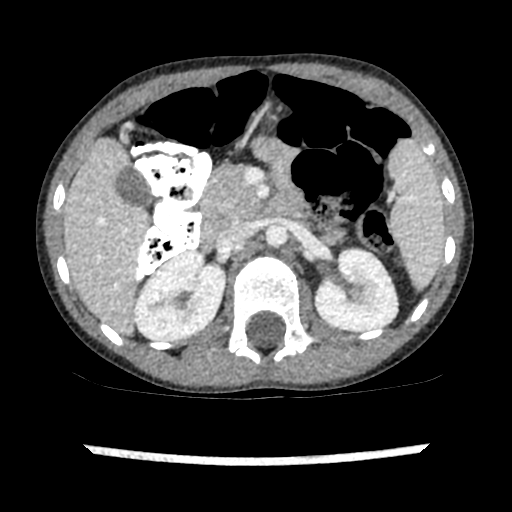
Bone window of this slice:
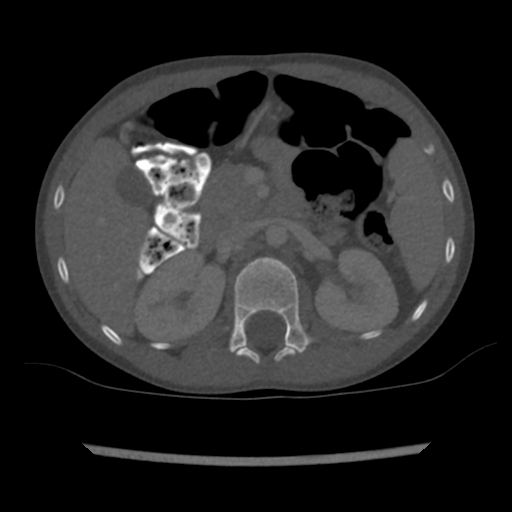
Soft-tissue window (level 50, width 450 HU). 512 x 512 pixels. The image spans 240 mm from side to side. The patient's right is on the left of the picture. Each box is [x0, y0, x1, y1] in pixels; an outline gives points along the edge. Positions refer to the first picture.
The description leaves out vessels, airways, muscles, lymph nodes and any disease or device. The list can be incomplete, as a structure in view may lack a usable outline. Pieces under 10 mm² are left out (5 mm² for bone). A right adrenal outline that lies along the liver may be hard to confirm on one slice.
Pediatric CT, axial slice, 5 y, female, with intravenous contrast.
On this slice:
[{"structure": "liver", "location": ["outline 104,136 115,138 131,160 120,166 113,176 114,195 124,207 144,209 148,215 135,259 131,316 133,336 120,333 87,307 75,288 65,255 66,196 74,175 92,152 94,140"]},
{"structure": "gallbladder", "location": ["[114, 165, 153, 208]"]},
{"structure": "large bowel", "location": ["outline 251,68 268,69 345,88 387,106 410,124 413,135 399,140 387,156 387,183 379,202 387,216 395,249 385,255 373,251 362,244 346,224 331,226 317,234 308,226 301,212 300,197 289,178 289,163 299,149 286,145 274,135 285,111 277,100 268,97 258,107 241,137 212,154 213,166 205,180 201,199 198,246 169,257 141,284 137,284 137,256 150,222 154,192 129,151 139,132 135,114 155,98 169,92"]},
{"structure": "right kidney", "location": ["outline 192,250 201,252 206,264 220,267 224,272 223,296 217,313 203,329 190,337 176,341 151,340 137,329 134,322 134,309 140,292 162,265"]},
{"structure": "duodenum", "location": ["outline 204,198 208,198 215,206 224,213 239,220 238,223 224,229 217,235 214,241 214,248 209,253 204,253 200,248 202,221 204,215", "[262, 192, 294, 216]"]},
{"structure": "pancreas", "location": ["[207, 164, 262, 218]", "[322, 227, 347, 245]"]},
{"structure": "vertebral canal", "location": ["[246, 310, 285, 347]"]},
{"structure": "small bowel", "location": ["outline 259,135 270,136 286,147 297,150 291,155 287,162 287,178 298,197 297,204 294,202 291,195 287,191 276,189 274,187 270,166 260,160 252,152 250,148 250,141"]},
{"structure": "stomach", "location": ["[257, 111, 279, 134]"]},
{"structure": "left kidney", "location": ["outline 348,248 361,248 375,254 391,278 397,295 398,312 383,327 349,331 326,323 318,314 315,294 323,277 329,277 345,292 352,285 341,275 337,266 339,253"]},
{"structure": "spleen", "location": ["outline 409,138 419,145 431,166 439,188 445,222 439,265 430,283 419,290 410,280 391,225 391,211 398,191 388,161 394,148"]},
{"structure": "bone", "location": ["[54, 186, 64, 208]", "[57, 258, 69, 282]", "[102, 325, 121, 344]", "[152, 342, 168, 349]", "outline 264,257 279,260 295,276 299,321 311,340 301,352 277,360 275,356 284,345 285,322 274,311 257,311 245,324 247,345 259,357 258,361 254,361 236,354 229,348 234,326 234,288 237,276 247,264", "[362, 330, 380, 339]", "[412, 301, 426, 320]", "[442, 179, 453, 201]", "[444, 238, 455, 261]"]},
{"structure": "body surface (skin)", "location": ["outline 294,53 343,56 377,66 399,80 440,126 457,157 471,202 473,246 463,284 444,319 418,348 389,369 354,385 321,391 189,393 148,383 88,347 66,323 48,292 36,248 37,205 48,167 63,140 81,118 115,86 139,72 192,58"]}]